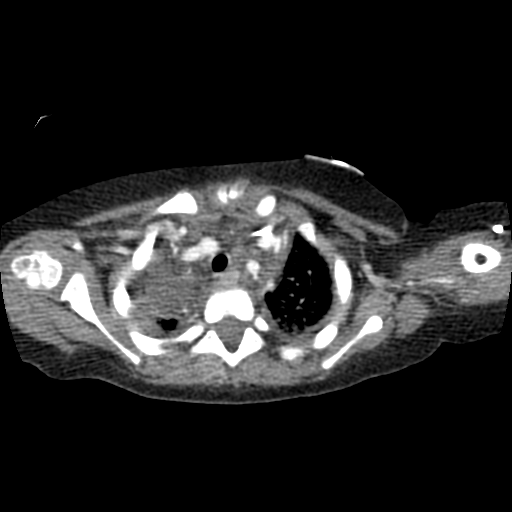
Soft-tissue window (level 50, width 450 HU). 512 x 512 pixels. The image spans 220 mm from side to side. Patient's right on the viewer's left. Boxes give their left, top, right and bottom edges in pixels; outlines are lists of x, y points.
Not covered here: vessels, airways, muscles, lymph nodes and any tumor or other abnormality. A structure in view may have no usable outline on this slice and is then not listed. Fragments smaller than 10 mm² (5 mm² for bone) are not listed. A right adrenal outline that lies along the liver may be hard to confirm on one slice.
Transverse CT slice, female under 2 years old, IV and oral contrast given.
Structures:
| Structure | Location |
|---|---|
| Spinal canal | left=216, top=318, right=243, bottom=345 |
| Left lung | outline (298, 235) (317, 251) (327, 265) (331, 280) (331, 302) (326, 312) (313, 324) (290, 329) (272, 315) (266, 296) (281, 281) (294, 239) |
| Esophagus | left=209, top=268, right=240, bottom=286 |
| Skeleton | left=12, top=251, right=61, bottom=288; outline (75, 273) (83, 275) (92, 309) (99, 321) (118, 343) (139, 358) (139, 361) (137, 363) (132, 361) (93, 322) (84, 318) (73, 309) (68, 300) (61, 299) (62, 292); left=113, top=282, right=131, bottom=317; left=130, top=330, right=166, bottom=355; outline (150, 227) (157, 227) (157, 232) (154, 237) (151, 248) (152, 251) (150, 259) (142, 268) (132, 269) (131, 262) (134, 252) (146, 238) (146, 234) (151, 230); left=157, top=192, right=197, bottom=213; left=173, top=324, right=203, bottom=341; outline (249, 327) (261, 339) (261, 346) (257, 350) (243, 357) (233, 366) (230, 365) (221, 356) (215, 353) (195, 353) (192, 351) (193, 347) (206, 335) (208, 331) (213, 330) (225, 349) (230, 353) (234, 353) (239, 347) (245, 330); left=204, top=288, right=253, bottom=323; left=218, top=189, right=235, bottom=202; left=255, top=317, right=267, bottom=330; left=256, top=196, right=274, bottom=215; left=283, top=348, right=301, bottom=359; left=299, top=223, right=315, bottom=242; left=313, top=322, right=337, bottom=348; outline (373, 315) (376, 315) (381, 319) (382, 326) (377, 331) (367, 333) (356, 340) (329, 367) (323, 367) (323, 362) (337, 353) (341, 348) (351, 341) (359, 333) (367, 320); left=334, top=258, right=351, bottom=303; left=461, top=243, right=500, bottom=272 |
| Outer skin contour | outline (302, 156) (326, 157) (352, 166) (415, 216) (427, 216) (477, 202) (491, 202) (505, 208) (510, 213) (510, 304) (495, 330) (474, 341) (445, 346) (403, 369) (336, 391) (248, 404) (206, 404) (145, 397) (101, 381) (53, 377) (23, 356) (1, 305) (4, 301) (0, 278) (2, 225) (62, 193) (123, 174) |